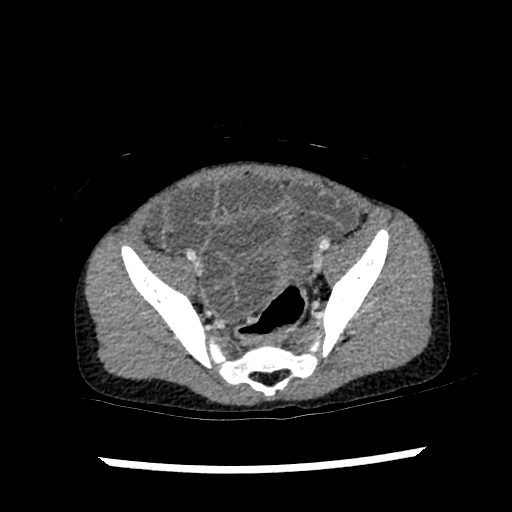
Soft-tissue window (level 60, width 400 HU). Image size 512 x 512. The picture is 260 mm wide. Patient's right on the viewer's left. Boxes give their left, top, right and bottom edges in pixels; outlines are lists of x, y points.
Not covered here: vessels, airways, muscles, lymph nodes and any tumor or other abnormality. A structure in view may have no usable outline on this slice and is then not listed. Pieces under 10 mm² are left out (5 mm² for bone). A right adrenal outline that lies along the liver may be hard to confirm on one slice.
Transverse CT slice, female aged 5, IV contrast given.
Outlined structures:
[{"structure": "small bowel", "location": ["outline (239, 176) (274, 177) (317, 188) (351, 206) (359, 216) (359, 223) (342, 236) (326, 234) (316, 240) (311, 251) (309, 274) (301, 285) (296, 284) (300, 263) (293, 247) (280, 238) (268, 243) (263, 249) (263, 257) (276, 265) (273, 294) (253, 315) (229, 321) (215, 313) (204, 296) (200, 284) (203, 267) (196, 251) (187, 247) (181, 253) (171, 253) (158, 248) (146, 236) (146, 221) (153, 206) (174, 192) with a hole (282, 199) (292, 201) (295, 208) (281, 210) (278, 203) with a hole (246, 208) (258, 210) (257, 224) (221, 224) (225, 213)"]},
{"structure": "large bowel", "location": ["outline (291, 284) (296, 286) (303, 295) (306, 303) (305, 310) (301, 320) (292, 331) (286, 333) (274, 332) (265, 324) (258, 321) (257, 318) (273, 299)"]},
{"structure": "bladder", "location": ["outline (246, 210) (255, 210) (257, 212) (257, 220) (255, 223) (223, 223) (223, 218) (226, 214)", "outline (276, 241) (282, 241) (289, 245) (297, 261) (297, 273) (295, 278) (277, 290) (275, 288) (278, 280) (278, 265) (275, 261) (268, 259) (265, 255) (266, 247) (269, 244)", "left=280, top=201, right=293, bottom=209"]},
{"structure": "rectum", "location": ["outline (253, 323) (259, 323) (263, 325) (272, 333) (277, 335) (277, 339) (272, 343) (261, 344) (250, 344) (241, 341) (236, 336) (234, 329) (235, 327)"]},
{"structure": "bone", "location": ["outline (123, 246) (130, 247) (156, 277) (189, 300) (203, 328) (205, 350) (211, 367) (205, 366) (185, 348) (158, 311) (136, 289) (128, 275) (121, 254)", "outline (211, 343) (218, 347) (227, 362) (239, 360) (248, 352) (265, 346) (279, 348) (294, 356) (309, 354) (317, 361) (312, 372) (306, 377) (293, 375) (292, 371) (287, 367) (271, 371) (250, 371) (247, 377) (266, 387) (273, 387) (288, 378) (283, 388) (276, 389) (272, 395) (266, 395) (246, 382) (236, 384) (228, 382) (220, 373) (223, 362) (218, 363) (212, 357)", "outline (382, 229) (388, 235) (386, 256) (382, 268) (360, 306) (324, 356) (322, 354) (325, 338) (323, 318) (332, 289) (361, 258) (376, 234)"]},
{"structure": "body surface (skin)", "location": ["outline (241, 160) (277, 162) (312, 170) (399, 208) (420, 226) (439, 259) (449, 307) (449, 353) (437, 375) (412, 387) (358, 401) (311, 409) (253, 413) (206, 413) (123, 401) (97, 392) (86, 382) (77, 360) (74, 303) (80, 274) (96, 243) (113, 225) (174, 180) (204, 166)"]}]